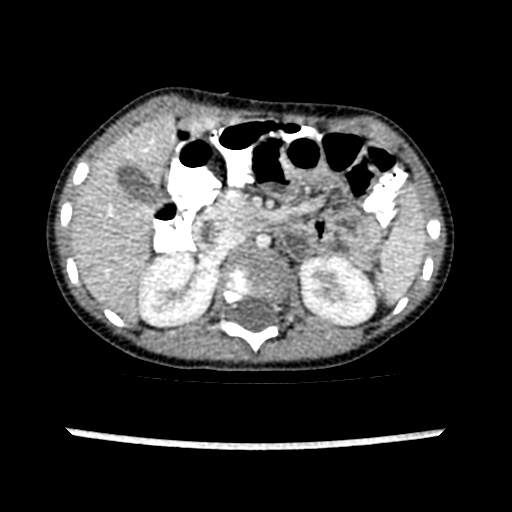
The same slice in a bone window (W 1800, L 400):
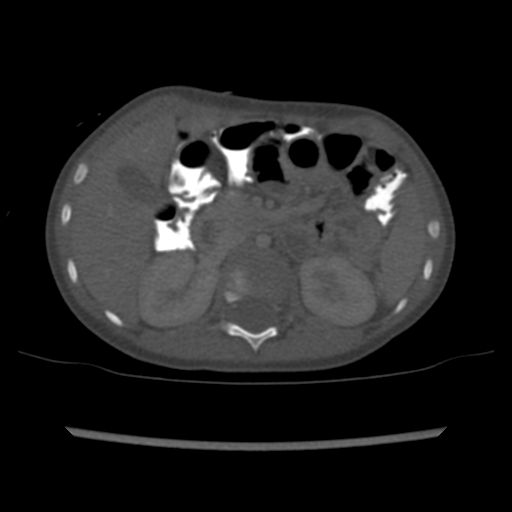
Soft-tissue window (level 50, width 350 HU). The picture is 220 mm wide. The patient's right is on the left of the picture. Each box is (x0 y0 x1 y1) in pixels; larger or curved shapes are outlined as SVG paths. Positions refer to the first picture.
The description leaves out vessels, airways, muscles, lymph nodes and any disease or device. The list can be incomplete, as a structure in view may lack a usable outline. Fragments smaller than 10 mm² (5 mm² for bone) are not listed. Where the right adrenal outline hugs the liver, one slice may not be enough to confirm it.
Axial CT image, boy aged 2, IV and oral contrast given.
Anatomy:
Vertebral canal at outline M248 296H261L268 299L275 310V315L271 322L266 327L258 331H251L245 328L237 321L235 316L236 305L241 299Z. Liver: outline M167 115L173 119V141L160 184L158 186L142 168L133 164L120 165L113 174L123 191L149 207L151 217L149 252L135 282L137 319L132 321L99 301L84 281L72 244L74 208L84 182L103 152L125 134Z; (180 118 214 129). Gallbladder: outline M123 166H131L140 169L155 186L158 192V196L150 202H144L122 188L116 180L115 175L117 170Z. The spleen is at outline M408 182L411 183L415 191L423 214L424 246L413 279L399 299L393 305H389L385 302L386 288L380 254L400 215V190Z. Pancreas: outline M226 194H241L250 205L253 212L251 214H206V212L217 204Z. The duodenum is at outline M207 216H242L267 222L277 228L295 230L309 238L313 253L298 262L289 256L279 235L275 231L255 229H225L217 235L215 243L211 247L202 250L195 239L193 229L196 220Z. Small bowel at outline M333 129L348 130L373 140L391 150L398 159L396 165L380 175L361 199V212L370 214L380 229L379 250L368 271L340 255L316 253L310 236L287 224L322 210L331 197L328 189L287 203L248 189L255 182L250 172L251 151L264 138L279 135L287 143L298 137H309L320 142L324 132Z. Large bowel: outline M256 117L308 124L323 135L320 140L302 135L286 141L278 133L261 138L252 145L249 155V173L254 180L242 189H226L194 217L191 235L196 251H155L151 208L161 197L162 178L176 144L177 127L187 131H206L231 119Z; outline M397 167L404 170L408 176L392 200L395 202L392 208L394 210L398 209V211L389 223L383 227L377 221L376 215L373 211L364 210L362 208L363 200L373 190V187L379 182V178L381 176L391 172Z. Right kidney at outline M180 252L192 256L197 270H217L215 288L207 307L199 316L177 325H154L146 321L139 312L137 292L140 276L153 261L167 254Z. The left kidney is at outline M325 256L343 259L370 281L375 293L376 306L373 314L365 321L355 325H339L319 317L304 303L301 291V266L310 258Z. Bone: (60 203 72 225); (67 258 77 283); (73 162 88 184); (104 309 123 326); outline M222 322L235 323L252 333H258L270 326H274L277 329V334L265 339L255 350L244 338L240 336L230 335L221 327Z; (224 270 247 302); (394 298 407 313); (422 258 432 280); (427 220 439 238). Body surface (skin) at outline M166 87L198 88L263 101L348 105L379 113L398 125L433 168L451 211V264L431 305L412 324L363 357L338 367L306 372L231 373L170 368L133 357L94 333L64 299L50 265L46 226L52 194L64 166L89 135L135 98Z.